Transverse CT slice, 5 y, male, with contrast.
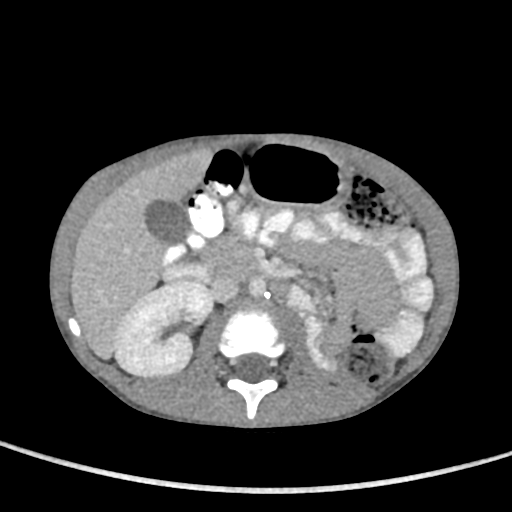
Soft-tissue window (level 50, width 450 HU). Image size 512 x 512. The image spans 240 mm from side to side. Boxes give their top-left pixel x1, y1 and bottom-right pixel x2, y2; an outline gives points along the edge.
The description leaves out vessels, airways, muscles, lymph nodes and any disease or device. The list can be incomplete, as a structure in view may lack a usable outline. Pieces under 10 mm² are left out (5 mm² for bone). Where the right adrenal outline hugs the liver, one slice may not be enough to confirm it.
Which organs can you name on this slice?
Liver, right kidney, gallbladder, duodenum, large intestine, pancreas, small intestine, spinal canal and stomach.
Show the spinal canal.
Outline [245, 355, 256, 355, 267, 359, 274, 367, 273, 375, 258, 382, 244, 381, 235, 376, 232, 372, 232, 368, 235, 362].
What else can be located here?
- Liver: outline [199, 148, 212, 148, 213, 152, 189, 192, 179, 200, 155, 198, 144, 206, 144, 225, 160, 242, 163, 251, 159, 277, 121, 316, 111, 339, 111, 355, 106, 360, 101, 359, 86, 341, 72, 301, 73, 255, 80, 233, 101, 200, 124, 180, 160, 160]; 28.2 cm²
- Right kidney: outline [178, 281, 199, 282, 210, 290, 213, 297, 211, 311, 202, 324, 195, 326, 188, 321, 180, 321, 169, 325, 162, 334, 165, 338, 180, 331, 189, 336, 193, 349, 188, 363, 177, 373, 159, 377, 125, 371, 116, 362, 112, 350, 120, 320, 140, 298]; 14.5 cm²
- Gallbladder: outline [156, 200, 176, 201, 185, 206, 192, 229, 180, 243, 176, 245, 165, 244, 148, 229, 145, 221, 145, 209, 149, 203]; 3.7 cm²
- Duodenum: outline [192, 254, 196, 254, 201, 260, 207, 262, 212, 266, 214, 271, 214, 277, 210, 285, 207, 285, 201, 281, 194, 279, 182, 279, 171, 281, 168, 283, 162, 280, 160, 275, 165, 268]; x1=269 y1=281 x2=288 y2=297; 3.0 cm²
- Large intestine: outline [220, 147, 233, 148, 241, 155, 244, 163, 241, 185, 225, 205, 225, 227, 219, 234, 210, 238, 199, 252, 192, 252, 162, 267, 165, 260, 163, 246, 178, 246, 193, 232, 194, 227, 185, 202, 186, 198, 212, 155]; outline [344, 162, 369, 174, 402, 198, 415, 216, 419, 228, 411, 226, 364, 228, 347, 219, 335, 204, 344, 192, 346, 185]; outline [352, 322, 358, 323, 373, 334, 375, 341, 383, 345, 393, 356, 396, 363, 395, 369, 387, 382, 378, 386, 372, 386, 355, 378, 343, 368, 342, 359, 350, 342, 352, 333, 349, 325]; 21.1 cm²
- Pancreas: outline [226, 231, 253, 248, 255, 260, 259, 265, 260, 272, 245, 283, 241, 283, 223, 275, 216, 276, 214, 266, 200, 257, 200, 253, 208, 242]; 4.4 cm²
- Small intestine: outline [244, 179, 250, 194, 266, 204, 306, 209, 333, 204, 346, 220, 364, 230, 412, 228, 421, 232, 428, 256, 427, 275, 435, 284, 435, 292, 424, 317, 423, 333, 407, 354, 396, 358, 373, 332, 352, 320, 348, 323, 350, 335, 338, 367, 324, 370, 314, 363, 308, 351, 304, 323, 283, 301, 288, 296, 290, 284, 295, 282, 315, 298, 323, 314, 330, 319, 335, 311, 330, 279, 322, 271, 295, 266, 268, 249, 242, 240, 228, 227, 226, 206, 240, 191]; 42.0 cm²
- Stomach: outline [263, 142, 296, 144, 332, 156, 344, 175, 340, 195, 317, 207, 279, 205, 254, 196, 245, 176, 246, 163, 253, 148]; 11.7 cm²
- Bones: x1=69 y1=318 x2=80 y2=335; outline [252, 311, 267, 314, 277, 331, 273, 345, 283, 344, 283, 350, 275, 357, 270, 357, 256, 351, 241, 353, 234, 357, 225, 355, 220, 349, 220, 344, 222, 342, 222, 334, 229, 320, 238, 312, 248, 313]; outline [231, 379, 239, 379, 249, 384, 256, 384, 266, 379, 272, 379, 276, 382, 277, 386, 275, 389, 268, 392, 261, 398, 257, 404, 255, 415, 252, 418, 249, 418, 247, 416, 247, 406, 244, 397, 236, 390, 229, 388, 227, 385, 228, 381]
- Skin surface: outline [208, 134, 311, 136, 345, 142, 398, 166, 431, 195, 454, 235, 459, 288, 455, 312, 445, 338, 427, 365, 409, 382, 376, 405, 345, 419, 245, 431, 171, 421, 143, 413, 114, 395, 80, 364, 59, 330, 49, 290, 52, 246, 68, 205, 80, 187, 109, 164, 162, 142]